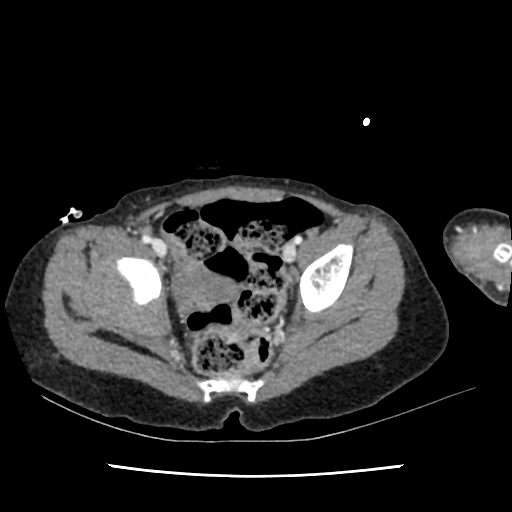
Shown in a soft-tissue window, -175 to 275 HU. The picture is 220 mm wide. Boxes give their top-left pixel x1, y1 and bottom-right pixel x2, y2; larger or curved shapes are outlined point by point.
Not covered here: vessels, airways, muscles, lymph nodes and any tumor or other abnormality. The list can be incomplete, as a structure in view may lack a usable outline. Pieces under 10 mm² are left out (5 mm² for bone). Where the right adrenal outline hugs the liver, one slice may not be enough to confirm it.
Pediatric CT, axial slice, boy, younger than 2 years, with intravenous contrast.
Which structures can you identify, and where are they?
Small intestine at outline [183, 206, 195, 207, 198, 212, 198, 218, 194, 221, 182, 224, 175, 230, 173, 233, 183, 246, 182, 249, 175, 250, 170, 248, 166, 243, 160, 232, 160, 225, 163, 218, 167, 214]. The large intestine is at outline [291, 197, 301, 198, 314, 206, 326, 221, 315, 229, 293, 236, 282, 246, 281, 255, 289, 283, 285, 303, 277, 319, 248, 331, 209, 330, 190, 337, 184, 322, 186, 314, 223, 300, 233, 300, 239, 284, 208, 269, 190, 255, 174, 259, 171, 252, 185, 248, 175, 232, 185, 224, 196, 222, 201, 207, 214, 200, 274, 201]. The urinary bladder is at outline [185, 256, 191, 257, 210, 272, 233, 280, 238, 285, 235, 296, 232, 299, 219, 299, 205, 306, 191, 308, 182, 317, 176, 307, 170, 282, 176, 262]. The rectum is at outline [209, 331, 232, 334, 261, 331, 272, 342, 273, 357, 266, 367, 250, 375, 202, 375, 193, 369, 190, 354, 194, 341]. The skeleton is at x1=117 y1=257 x2=161 y2=304; outline [220, 379, 229, 382, 235, 379, 247, 381, 250, 383, 261, 380, 263, 383, 256, 390, 255, 397, 252, 401, 248, 399, 248, 394, 245, 391, 239, 391, 234, 387, 229, 390, 210, 391, 208, 393, 209, 399, 206, 401, 204, 399, 205, 392, 199, 384, 201, 382, 209, 380]; x1=300 y1=244 x2=352 y2=312; x1=494 y1=244 x2=510 y2=262. Outer skin contour: outline [212, 170, 298, 182, 388, 214, 413, 243, 443, 303, 447, 337, 439, 356, 414, 379, 370, 407, 341, 417, 301, 421, 267, 431, 254, 431, 233, 423, 199, 433, 148, 427, 98, 415, 47, 391, 28, 370, 6, 311, 6, 294, 22, 259, 43, 236, 60, 224, 78, 226, 133, 192]; outline [476, 208, 491, 210, 510, 218, 511, 282, 508, 291, 510, 295, 506, 297, 496, 298, 481, 291, 452, 264, 444, 247, 444, 234, 449, 222, 458, 214].